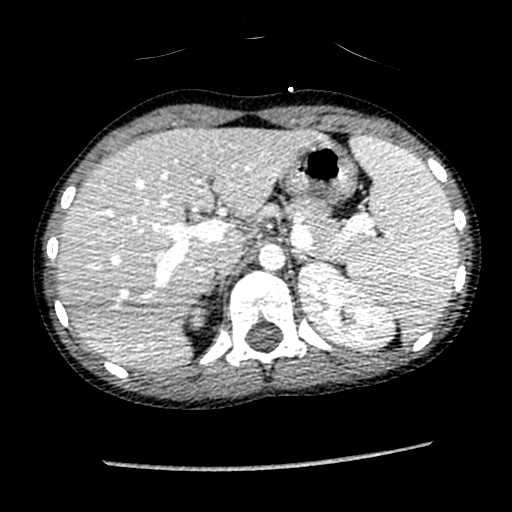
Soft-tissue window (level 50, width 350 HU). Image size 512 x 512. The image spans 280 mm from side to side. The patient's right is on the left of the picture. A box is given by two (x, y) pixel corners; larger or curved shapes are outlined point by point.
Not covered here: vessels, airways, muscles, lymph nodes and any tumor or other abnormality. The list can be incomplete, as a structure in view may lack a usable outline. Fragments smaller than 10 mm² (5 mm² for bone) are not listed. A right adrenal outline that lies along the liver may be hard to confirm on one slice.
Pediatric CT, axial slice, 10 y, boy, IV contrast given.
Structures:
[{"structure": "liver", "location": ["outline (179, 128) (308, 129) (322, 135) (300, 148) (284, 164) (241, 257) (184, 317) (182, 330) (192, 349) (191, 361) (173, 369) (135, 371) (92, 349) (72, 326) (57, 283) (60, 234) (79, 185) (100, 160) (140, 138)"], "area": "115.6 cm²"},
{"structure": "spinal canal", "location": ["(247, 324)-(280, 352)"]},
{"structure": "stomach", "location": ["outline (324, 141) (338, 142) (353, 159) (358, 174) (355, 188) (346, 198) (336, 203) (289, 194) (284, 188) (284, 178) (309, 148)"], "area": "10.2 cm²"},
{"structure": "pancreas", "location": ["outline (292, 198) (319, 201) (331, 208) (332, 215) (341, 229) (353, 238) (339, 262) (317, 258) (312, 255) (310, 250) (314, 242) (314, 237) (311, 231) (300, 220) (289, 218) (284, 212) (285, 203)"], "area": "7.0 cm²"},
{"structure": "left kidney", "location": ["outline (310, 261) (333, 266) (360, 293) (392, 315) (395, 332) (384, 346) (368, 352) (346, 349) (328, 341) (314, 328) (300, 301) (297, 281) (299, 269)"], "area": "17.0 cm²"},
{"structure": "spleen", "location": ["outline (354, 135) (383, 138) (417, 155) (439, 181) (453, 211) (458, 263) (449, 303) (440, 319) (408, 347) (401, 343) (400, 327) (393, 313) (360, 290) (345, 270) (346, 259) (354, 245) (381, 233) (368, 206) (372, 179) (350, 150) (349, 140)"], "area": "46.2 cm²"},
{"structure": "bones", "location": ["(47, 237)-(57, 258)", "(55, 301)-(67, 326)", "(61, 186)-(75, 208)", "(104, 362)-(127, 378)", "outline (257, 271) (267, 272) (286, 285) (292, 303) (295, 330) (298, 331) (305, 319) (329, 348) (317, 347) (299, 335) (297, 339) (305, 346) (305, 352) (301, 356) (296, 353) (291, 356) (280, 355) (266, 362) (248, 358) (241, 359) (234, 365) (227, 359) (233, 349) (229, 347) (214, 360) (202, 363) (201, 360) (223, 330) (232, 337) (232, 291) (241, 279) with a hole (257, 322) (274, 323) (284, 334) (280, 344) (269, 354) (254, 351) (244, 339) (247, 331)", "(413, 332)-(431, 350)", "(428, 158)-(446, 181)", "(454, 210)-(465, 229)", "(454, 266)-(465, 290)"]},
{"structure": "skin surface", "location": ["outline (188, 88) (238, 95) (293, 89) (348, 94) (394, 113) (445, 155) (459, 174) (475, 210) (481, 240) (481, 265) (467, 317) (442, 352) (413, 371) (374, 385) (326, 395) (270, 397) (232, 407) (197, 411) (158, 409) (125, 401) (94, 387) (66, 362) (44, 326) (32, 277) (34, 238) (50, 192) (81, 150) (107, 124) (144, 100)"]}]